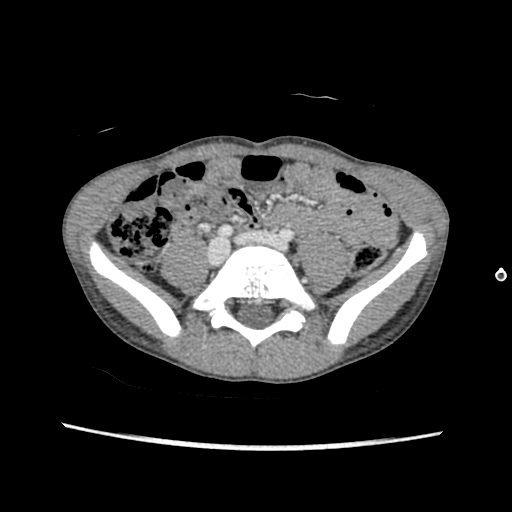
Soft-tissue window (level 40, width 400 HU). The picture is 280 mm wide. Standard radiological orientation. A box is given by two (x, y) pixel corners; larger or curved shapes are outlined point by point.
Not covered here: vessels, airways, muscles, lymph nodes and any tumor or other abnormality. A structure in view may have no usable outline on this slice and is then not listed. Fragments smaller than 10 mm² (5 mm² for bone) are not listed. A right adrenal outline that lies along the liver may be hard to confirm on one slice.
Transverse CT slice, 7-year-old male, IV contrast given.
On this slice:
Small intestine at outline (228, 154) (290, 158) (329, 166) (355, 176) (380, 193) (396, 210) (400, 221) (397, 243) (391, 248) (380, 241) (350, 245) (330, 231) (298, 235) (289, 226) (242, 232) (240, 224) (247, 219) (238, 214) (222, 222) (201, 220) (193, 234) (174, 239) (177, 218) (169, 205) (158, 202) (134, 206) (121, 202) (139, 183) (166, 168) (190, 160). Large intestine: outline (159, 204) (168, 207) (173, 212) (175, 217) (173, 236) (158, 265) (151, 271) (142, 271) (131, 266) (112, 249) (106, 236) (106, 223) (110, 214) (120, 206) (152, 208); (348, 244)-(388, 278). The bones are at outline (95, 243) (103, 254) (119, 270) (153, 292) (170, 308) (180, 327) (177, 334) (171, 336) (164, 333) (148, 309) (138, 299) (94, 268) (90, 258) (90, 249); outline (251, 246) (267, 247) (282, 254) (314, 305) (308, 309) (285, 297) (266, 298) (259, 294) (257, 297) (227, 297) (222, 302) (223, 308) (247, 328) (265, 329) (292, 310) (303, 316) (305, 320) (297, 331) (278, 330) (255, 345) (231, 327) (221, 325) (215, 328) (211, 323) (217, 309) (215, 307) (194, 307) (194, 302) (224, 265) (236, 253) (246, 251); outline (415, 233) (422, 235) (426, 246) (426, 254) (400, 274) (362, 308) (353, 321) (343, 343) (332, 343) (328, 334) (339, 309) (352, 296) (374, 284) (392, 270) (403, 257). Skin surface at outline (220, 135) (252, 141) (279, 136) (312, 138) (358, 158) (406, 170) (438, 194) (448, 215) (443, 260) (423, 309) (402, 335) (382, 350) (324, 375) (275, 384) (224, 381) (192, 373) (133, 347) (100, 319) (86, 298) (64, 247) (63, 219) (71, 199) (88, 181) (111, 168) (155, 156) (192, 140).